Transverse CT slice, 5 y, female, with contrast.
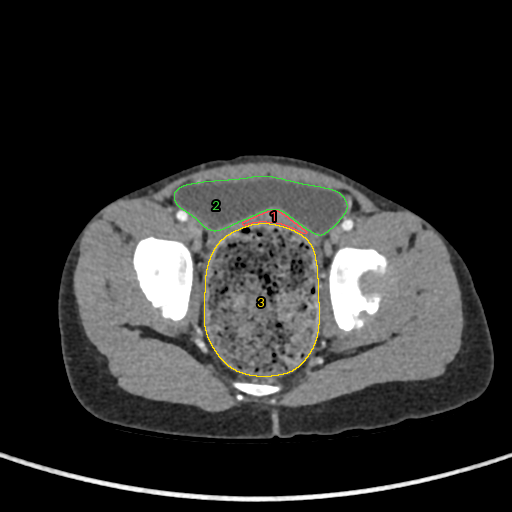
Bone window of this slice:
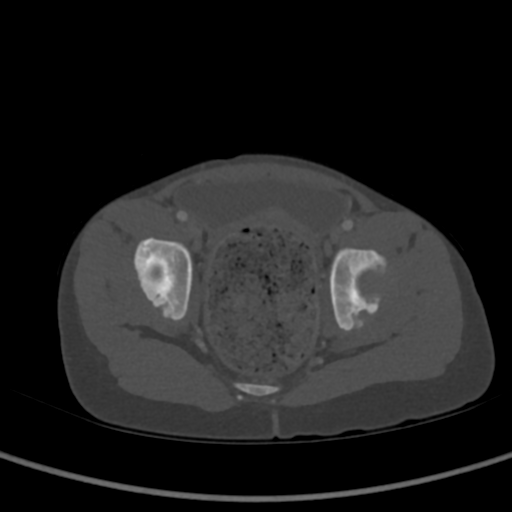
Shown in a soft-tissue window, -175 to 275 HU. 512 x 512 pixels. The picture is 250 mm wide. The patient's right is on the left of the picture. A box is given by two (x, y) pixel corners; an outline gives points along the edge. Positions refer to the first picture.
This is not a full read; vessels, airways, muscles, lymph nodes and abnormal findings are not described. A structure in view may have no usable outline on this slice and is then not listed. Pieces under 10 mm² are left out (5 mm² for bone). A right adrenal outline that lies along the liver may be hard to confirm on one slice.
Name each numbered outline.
1: uterus with cervix
2: bladder
3: rectum
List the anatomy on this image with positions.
- Bladder: outline (252, 176) (272, 176) (335, 190) (344, 197) (346, 211) (332, 228) (321, 235) (306, 229) (278, 209) (267, 209) (214, 231) (204, 227) (174, 200) (174, 192) (186, 184); area 16.2 cm²
- Rectum: outline (258, 223) (283, 226) (301, 234) (311, 244) (317, 265) (319, 324) (313, 348) (298, 367) (271, 376) (249, 375) (228, 366) (212, 347) (204, 326) (205, 275) (214, 248) (231, 232); area 36.0 cm²
- Uterus with cervix: outline (271, 210) (277, 210) (281, 212) (307, 232) (302, 233) (291, 227) (275, 222) (260, 221) (245, 225) (242, 224) (242, 222) (250, 218); area 1.3 cm²
- Bone: outline (149, 237) (179, 242) (190, 254) (192, 280) (188, 305) (184, 316) (178, 320) (163, 316) (162, 309) (155, 307) (146, 297) (137, 278) (133, 263) (136, 247) (142, 240); (235, 383)-(278, 395); outline (343, 248) (373, 249) (386, 262) (382, 272) (378, 268) (376, 270) (368, 269) (358, 277) (357, 282) (361, 294) (367, 299) (377, 296) (379, 298) (378, 308) (372, 314) (362, 310) (357, 316) (363, 322) (362, 325) (354, 326) (347, 331) (339, 327) (335, 319) (329, 287) (332, 263) (336, 254)
- Body surface (skin): outline (250, 154) (289, 156) (341, 172) (416, 213) (447, 239) (469, 271) (492, 342) (491, 377) (478, 396) (450, 411) (388, 427) (280, 439) (206, 439) (153, 433) (104, 421) (81, 404) (66, 374) (58, 321) (62, 271) (81, 230) (103, 207) (133, 190) (196, 164)